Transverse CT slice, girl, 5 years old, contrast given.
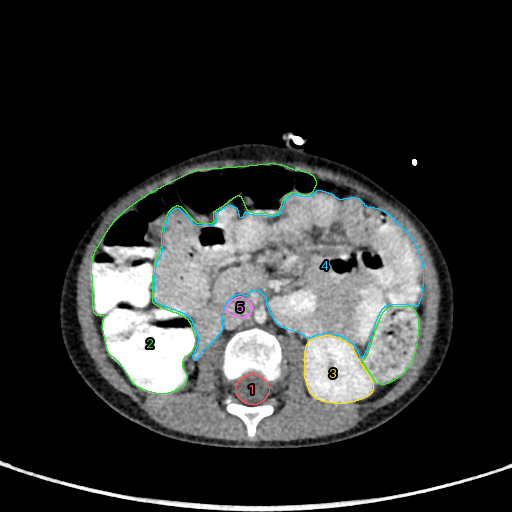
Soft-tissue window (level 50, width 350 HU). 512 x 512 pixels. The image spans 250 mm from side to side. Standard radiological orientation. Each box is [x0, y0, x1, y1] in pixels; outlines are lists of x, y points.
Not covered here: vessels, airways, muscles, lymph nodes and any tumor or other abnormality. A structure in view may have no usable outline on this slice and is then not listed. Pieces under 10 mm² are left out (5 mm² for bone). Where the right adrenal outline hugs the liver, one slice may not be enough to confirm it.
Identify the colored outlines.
1: vertebral canal
2: large bowel
3: left kidney
4: small bowel
5: duodenum
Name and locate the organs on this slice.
- Vertebral canal: [235, 373, 269, 404]
- Duodenum: [226, 296, 252, 317]
- Small bowel: outline 316,190 331,193 339,199 359,198 368,207 379,208 389,214 409,234 423,267 418,305 385,306 377,317 367,349 360,357 355,347 339,335 323,333 307,338 281,327 270,314 265,297 253,290 247,296 237,294 225,304 221,332 194,360 192,355 198,336 192,321 153,298 155,266 162,251 164,226 170,212 179,208 196,225 213,224 216,212 227,205 236,207 240,217 244,212 273,216 280,212 289,195 309,196
- Large bowel: outline 268,163 310,173 316,180 313,191 309,194 289,193 275,214 248,211 238,195 213,213 212,223 196,223 177,205 168,212 161,232 160,251 153,267 152,301 188,319 195,345 182,362 187,378 181,387 168,393 155,393 136,386 108,353 102,330 104,317 93,312 91,262 96,247 125,209 189,172; outline 391,306 410,306 415,310 418,318 418,337 413,358 406,370 394,380 380,384 374,381 362,360 368,352 380,315
- Left kidney: outline 324,335 340,338 353,348 373,382 373,390 369,395 355,401 334,403 317,399 309,392 304,378 305,346 312,338
- Bone: [224, 329, 280, 379]; outline 231,403 247,407 270,406 272,408 272,411 257,423 255,431 251,435 248,432 247,426 243,420 228,410 228,405
- Body surface (skin): outline 245,143 292,148 363,172 415,213 433,235 446,260 453,287 453,327 441,366 425,389 403,410 381,425 350,439 319,447 286,449 257,446 230,449 172,439 129,420 104,402 81,377 66,350 60,324 64,275 78,242 96,217 129,188 167,167 217,148